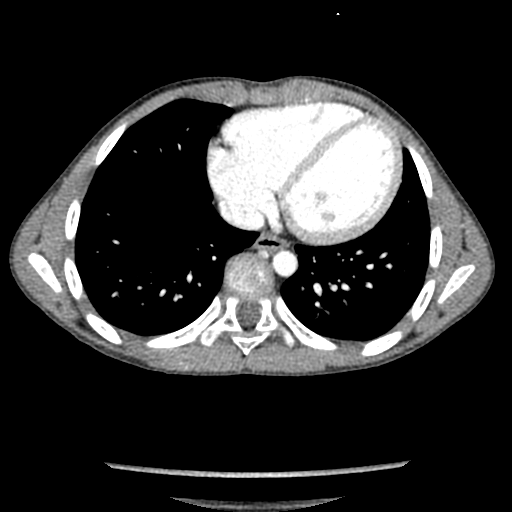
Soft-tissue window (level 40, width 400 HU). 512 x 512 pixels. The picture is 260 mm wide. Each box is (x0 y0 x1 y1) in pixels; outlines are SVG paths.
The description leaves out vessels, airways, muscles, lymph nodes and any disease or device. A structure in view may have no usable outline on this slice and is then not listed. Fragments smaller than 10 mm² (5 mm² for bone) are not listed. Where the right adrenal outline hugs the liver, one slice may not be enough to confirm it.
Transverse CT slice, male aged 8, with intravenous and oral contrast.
Outlined structures:
The right lung is at outline M178 100H196L230 109V113L215 124L207 140L205 177L215 212L233 228L249 232L251 243L225 259L219 288L194 319L171 331L136 333L110 322L90 299L76 264V236L82 204L100 165L129 128Z with a hole M190 269L194 279L188 285L185 275Z with a hole M175 291L184 295L176 303L171 300Z; area 68.6 cm². Heart at outline M302 104H334L361 110L384 125L399 147L400 174L391 200L369 227L351 237L312 240L268 227H246L227 219L215 202L206 158L221 128L247 112Z; area 56.0 cm². Vertebral canal: outline M248 300L253 301L257 304L260 310V317L254 325L244 326L239 322L236 316V310L242 302Z. The esophagus is at (257 235 284 250). The left lung is at outline M405 153L410 156L417 172L429 222L427 264L415 298L388 329L368 339L332 336L311 329L292 312L282 296V286L300 267L296 247L317 249L337 246L372 230L390 209L402 185Z with a hole M338 277L350 285L352 289L349 292H331L327 288V282H334Z with a hole M314 281L324 288L319 299L330 311L329 315L313 305L316 298L311 284Z; area 33.7 cm². The bone is at outline M32 253L41 256L47 262L60 285L61 289L58 292H56L43 279L30 263L28 257Z; outline M67 259L73 263L75 271L79 278L80 288L77 297H75L72 294L65 277L64 265Z; outline M74 201L79 206V216L75 232L69 238L66 236L65 233V221L68 209Z; outline M90 314L101 319L111 326L117 334L119 342H111L98 333L91 326L87 319Z; outline M122 125H124L123 131L111 149L99 163H96V156L100 146L109 135Z; outline M216 297L220 303L219 313L210 323H215L225 314L227 300L229 298H234L237 300L235 305V317L240 327L238 331L220 330L209 345H206L201 341L204 330H202L193 340L175 347L156 348L149 344V342L156 338L180 330L192 323L211 305Z; outline M264 300H268L270 302V311L276 321V325L273 329L269 330L267 332V335L246 354L241 348L243 343L241 341L238 343V345L234 342L233 338L238 336L252 338L260 336L263 333L262 331L257 329L256 326L262 316L261 303Z; outline M278 298L282 300L287 309L300 324L307 330L330 342L334 346L333 348H313L303 343L280 316L276 308V301Z; outline M394 332H398L400 334V337L393 345L373 355H365L363 353L368 343Z; outline M411 147L422 159L429 172L432 186V194L430 196L426 194L422 185L418 169L410 152Z; outline M432 280L434 282V288L431 297L421 315L417 319H414L412 316V308L414 303L423 287Z; outline M437 227L439 228L442 237V252L438 264L434 266L430 262V241L432 231Z; outline M469 265H472L474 269L460 286L440 303L438 300L453 273L462 266Z. Body surface (skin) at outline M215 76L251 80L289 76L332 78L367 90L397 111L423 139L487 236L493 253L494 272L489 288L478 304L440 335L398 359L365 369L305 376H193L144 369L93 349L49 318L23 293L10 267L11 243L25 216L88 141L128 106L163 86Z.